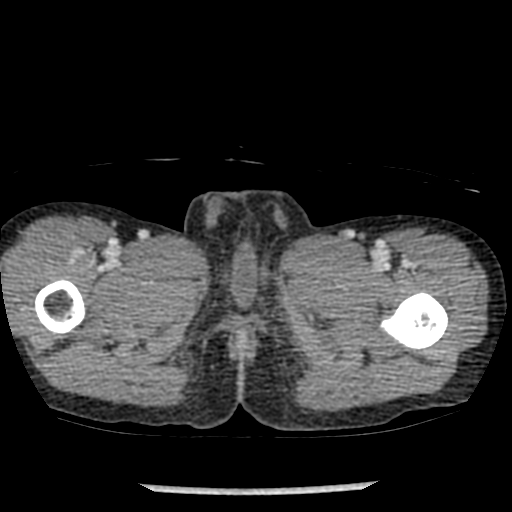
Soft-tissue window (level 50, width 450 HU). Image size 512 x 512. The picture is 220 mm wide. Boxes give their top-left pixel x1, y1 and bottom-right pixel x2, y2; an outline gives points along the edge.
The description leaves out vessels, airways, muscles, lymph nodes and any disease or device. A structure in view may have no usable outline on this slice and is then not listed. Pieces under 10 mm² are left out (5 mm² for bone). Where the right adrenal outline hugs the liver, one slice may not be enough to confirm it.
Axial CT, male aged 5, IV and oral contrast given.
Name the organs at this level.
Gonad (testis), right proximal femur and left proximal femur.
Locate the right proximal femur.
At x1=34 y1=279 x2=85 y2=333; 3.9 cm².
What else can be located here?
- Gonad (testis): x1=206 y1=195 x2=225 y2=227
- Left proximal femur: outline [417, 293, 433, 295, 447, 313, 447, 324, 441, 338, 435, 344, 422, 349, 412, 349, 404, 345, 380, 327, 379, 324, 383, 318, 390, 317, 404, 299]; 4.9 cm²
- Skin surface: outline [246, 188, 283, 192, 320, 222, 378, 215, 421, 215, 457, 223, 480, 237, 501, 268, 509, 298, 491, 354, 468, 395, 453, 405, 412, 413, 380, 425, 335, 431, 277, 430, 243, 415, 207, 429, 105, 423, 70, 415, 51, 405, 32, 379, 1, 305, 4, 301, 0, 272, 1, 225, 24, 210, 61, 201, 100, 204, 152, 222, 173, 224, 204, 194]